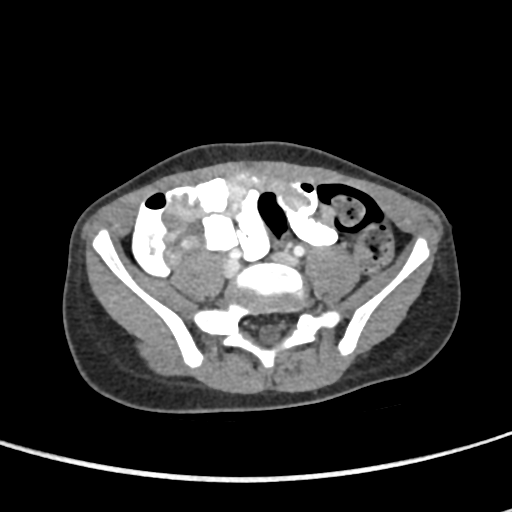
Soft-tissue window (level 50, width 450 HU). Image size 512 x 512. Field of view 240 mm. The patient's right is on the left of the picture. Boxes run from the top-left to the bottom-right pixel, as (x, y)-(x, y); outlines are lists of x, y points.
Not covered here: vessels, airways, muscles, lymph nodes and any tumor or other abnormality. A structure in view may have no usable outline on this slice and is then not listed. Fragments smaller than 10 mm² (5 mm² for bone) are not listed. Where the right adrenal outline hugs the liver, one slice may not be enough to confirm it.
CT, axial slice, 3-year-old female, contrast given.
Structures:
[{"structure": "small intestine", "location": ["outline (237, 171) (288, 180) (312, 176) (316, 208) (310, 216) (321, 226) (335, 231) (335, 241) (311, 245) (297, 236) (278, 194) (266, 188) (258, 194) (255, 203) (270, 249) (263, 258) (255, 261) (244, 259) (239, 245) (222, 252) (201, 248) (190, 253) (166, 277) (147, 273) (131, 249) (134, 225) (143, 200) (159, 190) (193, 186)"]},
{"structure": "large intestine", "location": ["outline (265, 190) (271, 190) (276, 194) (277, 202) (284, 210) (291, 230) (285, 245) (282, 250) (278, 252) (273, 251) (271, 248) (263, 219) (257, 208) (258, 198)", "outline (328, 182) (346, 183) (368, 192) (387, 215) (393, 235) (394, 256) (383, 269) (372, 273) (360, 271) (348, 250) (336, 245) (337, 231) (322, 225) (312, 217) (318, 206) (315, 186)"]},
{"structure": "skeleton", "location": ["outline (103, 230) (107, 232) (119, 260) (134, 282) (148, 295) (176, 314) (182, 321) (202, 356) (202, 360) (197, 366) (192, 367) (186, 363) (174, 335) (163, 319) (112, 271) (94, 248) (94, 239)", "outline (232, 305) (240, 306) (246, 311) (237, 323) (237, 328) (241, 336) (262, 350) (273, 351) (273, 363) (270, 366) (266, 366) (251, 351) (236, 345) (226, 344) (224, 335) (205, 331) (195, 320) (195, 316) (199, 312) (206, 310) (226, 310)", "outline (255, 264) (279, 264) (294, 270) (299, 276) (300, 280) (298, 290) (295, 293) (282, 292) (263, 295) (252, 289) (241, 287) (238, 284) (238, 277) (245, 270)", "outline (329, 312) (334, 312) (337, 315) (338, 318) (335, 324) (331, 326) (322, 326) (318, 328) (310, 341) (289, 347) (286, 347) (284, 345) (285, 341) (296, 329) (298, 321) (301, 316) (307, 314) (314, 317) (319, 317)", "outline (419, 239) (425, 241) (428, 249) (428, 255) (373, 309) (359, 334) (353, 350) (347, 354) (343, 354) (339, 349) (339, 344) (355, 312) (358, 308) (378, 294) (397, 276) (408, 260) (416, 242)"]},
{"structure": "outer skin contour", "location": ["outline (255, 141) (289, 142) (322, 150) (422, 194) (441, 210) (451, 227) (459, 274) (459, 310) (449, 338) (428, 363) (408, 375) (300, 407) (247, 413) (172, 414) (135, 409) (105, 397) (93, 389) (78, 371) (63, 324) (62, 300) (68, 251) (77, 221) (99, 198) (174, 154) (206, 144)"]}]